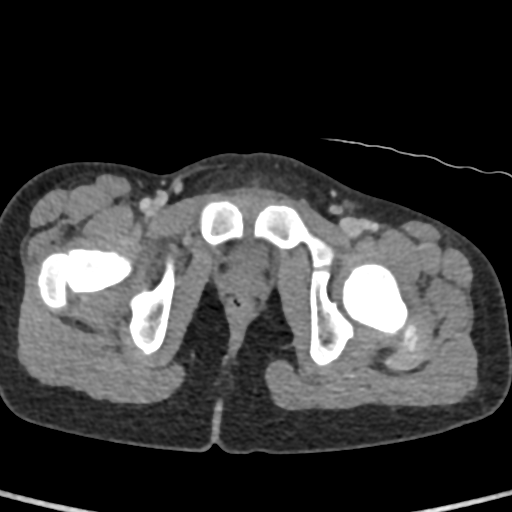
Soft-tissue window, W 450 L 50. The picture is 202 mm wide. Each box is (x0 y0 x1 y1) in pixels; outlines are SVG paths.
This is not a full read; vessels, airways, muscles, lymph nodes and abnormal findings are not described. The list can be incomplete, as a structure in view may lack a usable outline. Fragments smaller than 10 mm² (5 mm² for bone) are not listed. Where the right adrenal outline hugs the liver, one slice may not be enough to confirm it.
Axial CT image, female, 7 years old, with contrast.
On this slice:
Urinary bladder at outline M247 241L257 242L262 244L267 249V265L259 271L243 273L237 271L230 266L229 254L231 250L237 245Z. The rectum is at outline M231 295L249 296L254 300V307L252 311L245 321L239 326L235 325L232 322L226 308V298Z. The right proximal femur is at outline M74 249L120 255L131 263V269L118 281L97 290L75 291L65 281L63 283L65 304L53 307L44 300L38 284L42 264L52 254H67Z. The left proximal femur is at outline M367 264L385 267L395 280L406 310L405 320L397 331H383L362 323L354 319L344 307L343 287L346 280L355 269Z; (405 325 416 350). Other bones: outline M169 268L173 273V291L165 333L161 344L154 351L146 353L134 342L130 332L132 318L131 302L138 294L155 289Z; outline M214 202H228L236 207L239 211L242 220V230L238 236L225 239L218 243H210L205 239L202 233V214L204 209L209 204Z; outline M269 206H286L292 209L307 231L331 253V259L324 267L328 275L326 294L351 325L352 334L340 353L328 363H317L310 353V292L312 276L316 270L312 252L304 242L292 247H281L255 232L258 216Z. The skin surface is at outline M232 152H267L293 158L352 188L426 214L472 242L491 265L510 300L507 305L511 334L510 399L474 423L437 435L367 449L307 455L220 451L189 453L120 445L41 427L2 407L1 204L34 176L70 162H113L170 173L197 160Z.